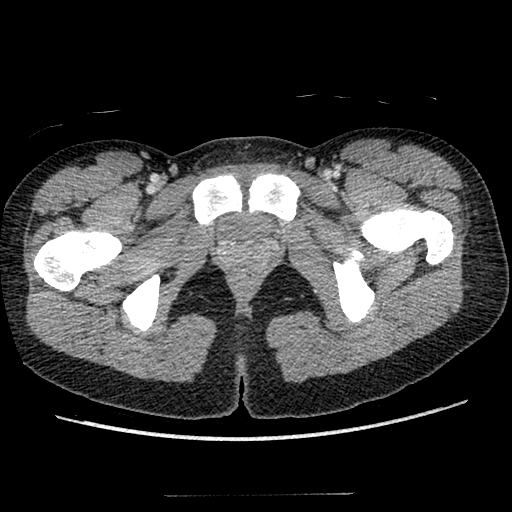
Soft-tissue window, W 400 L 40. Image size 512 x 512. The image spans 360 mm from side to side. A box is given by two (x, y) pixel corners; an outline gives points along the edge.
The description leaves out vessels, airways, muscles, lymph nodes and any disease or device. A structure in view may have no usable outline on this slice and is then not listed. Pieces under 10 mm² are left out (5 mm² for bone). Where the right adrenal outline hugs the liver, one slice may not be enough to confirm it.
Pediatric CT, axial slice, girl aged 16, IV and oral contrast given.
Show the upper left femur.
Outline (393, 211) (435, 212) (442, 215) (451, 226) (452, 243) (449, 253) (439, 262) (432, 264) (426, 260) (428, 241) (425, 237) (415, 239) (410, 245) (400, 250) (383, 249) (368, 241) (361, 230) (365, 223) (377, 215); area 15.6 cm².
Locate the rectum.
Outline (246, 260) (255, 262) (259, 269) (259, 275) (257, 279) (249, 285) (243, 285) (239, 283) (236, 280) (234, 273) (236, 265) (239, 262); area 2.6 cm².
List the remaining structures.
Upper right femur: outline (70, 232) (108, 234) (119, 241) (120, 250) (111, 259) (85, 269) (73, 288) (63, 290) (46, 282) (38, 273) (34, 261) (46, 243); area 16.1 cm²
Bladder: outline (254, 213) (265, 214) (273, 220) (275, 223) (275, 231) (270, 237) (238, 242) (222, 241) (218, 237) (217, 225) (219, 220) (228, 216); area 7.2 cm²
Remaining bones: outline (155, 275) (159, 278) (157, 309) (150, 326) (147, 329) (142, 330) (134, 326) (130, 322) (123, 308) (123, 303) (125, 299) (140, 285); outline (226, 175) (231, 175) (239, 187) (241, 193) (241, 209) (238, 211) (231, 210) (221, 213) (205, 224) (199, 222) (194, 211) (194, 189) (203, 180); outline (265, 174) (285, 176) (297, 186) (298, 194) (295, 202) (295, 215) (293, 218) (283, 219) (269, 211) (260, 209) (252, 211) (250, 209) (248, 202) (250, 198) (250, 187) (257, 177); outline (352, 259) (355, 262) (363, 280) (373, 293) (371, 307) (358, 321) (350, 320) (342, 310) (338, 292) (338, 283) (334, 272) (335, 263) (342, 264) (347, 260); (354, 251)-(361, 258)
Body surface (skin): outline (376, 127) (406, 128) (430, 134) (456, 148) (470, 161) (491, 197) (510, 262) (510, 294) (497, 321) (480, 339) (433, 374) (389, 397) (329, 415) (258, 419) (243, 409) (237, 409) (222, 417) (188, 421) (125, 411) (91, 401) (46, 381) (25, 363) (1, 295) (1, 216) (16, 186) (43, 160) (69, 146) (96, 140) (128, 140) (174, 154) (210, 140) (236, 136) (270, 136) (313, 146) (352, 130)